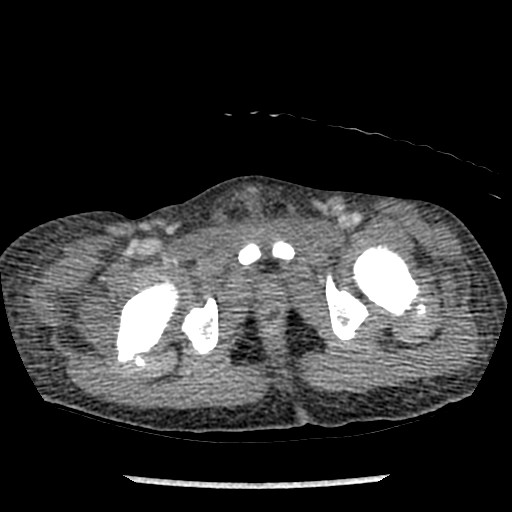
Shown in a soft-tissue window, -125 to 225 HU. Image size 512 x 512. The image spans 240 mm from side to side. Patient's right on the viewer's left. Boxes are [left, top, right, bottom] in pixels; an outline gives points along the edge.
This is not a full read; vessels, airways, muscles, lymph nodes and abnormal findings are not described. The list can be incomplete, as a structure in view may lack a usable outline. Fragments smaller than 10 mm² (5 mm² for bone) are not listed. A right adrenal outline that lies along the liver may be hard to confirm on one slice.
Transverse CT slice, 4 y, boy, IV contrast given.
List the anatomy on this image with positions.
| Structure | Location |
|---|---|
| Rectum | [262, 303, 284, 331] |
| Prostate gland | [257, 274, 285, 301] |
| Upper right femur | outline 170,281 178,282 180,295 165,333 157,345 143,355 144,366 120,363 115,353 115,341 123,302 144,288 |
| Upper left femur | outline 375,242 381,242 393,248 407,261 413,278 424,297 426,310 424,317 414,313 398,317 388,314 376,305 355,282 352,276 354,259 362,250 |
| Remaining bones | [182, 298, 218, 354]; [238, 244, 260, 264]; [272, 241, 294, 259]; outline 328,276 330,276 338,291 346,291 365,306 368,313 354,330 353,337 346,340 338,337 332,329 325,291 |
| Body surface (skin) | outline 248,175 267,176 322,189 418,199 436,204 456,216 483,249 506,298 495,344 473,388 461,399 415,419 250,433 149,431 105,423 50,403 36,386 22,359 1,303 1,248 26,231 56,218 90,211 138,216 181,202 225,180 |